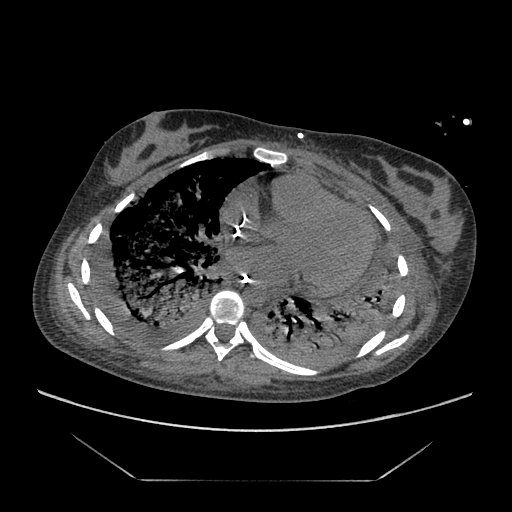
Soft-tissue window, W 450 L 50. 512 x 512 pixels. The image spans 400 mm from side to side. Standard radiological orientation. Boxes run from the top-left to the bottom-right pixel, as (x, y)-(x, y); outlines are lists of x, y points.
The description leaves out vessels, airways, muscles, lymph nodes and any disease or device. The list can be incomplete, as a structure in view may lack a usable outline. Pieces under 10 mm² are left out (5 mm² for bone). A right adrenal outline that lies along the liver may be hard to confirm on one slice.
Axial CT image, girl aged 15.
Structures:
Right breast at outline (170, 110) (209, 110) (238, 115) (248, 121) (248, 133) (244, 137) (210, 143) (160, 163) (115, 191) (99, 187) (90, 175) (90, 168) (105, 142) (133, 122). The right lung is at outline (226, 157) (250, 158) (262, 162) (266, 168) (240, 182) (226, 195) (218, 209) (219, 228) (216, 233) (208, 236) (202, 224) (197, 227) (193, 236) (207, 249) (205, 252) (190, 259) (185, 266) (174, 264) (173, 259) (166, 255) (159, 259) (162, 265) (156, 268) (150, 265) (136, 267) (127, 259) (115, 261) (110, 228) (123, 210) (177, 170) (204, 160). Spinal canal: (215, 323)-(234, 341). Heart at outline (271, 171) (291, 171) (319, 180) (358, 204) (370, 216) (375, 231) (373, 255) (363, 274) (347, 289) (325, 297) (309, 298) (261, 283) (246, 267) (229, 268) (224, 263) (220, 213) (225, 199) (241, 183). The esophagus is at (232, 270)-(253, 288). The left breast is at outline (345, 134) (373, 138) (425, 158) (439, 165) (457, 182) (470, 205) (474, 221) (475, 247) (468, 262) (452, 266) (432, 256) (397, 206) (379, 188) (339, 159) (335, 145). Skeleton: outline (69, 284) (71, 284) (76, 289) (81, 303) (89, 315) (87, 318) (73, 301) (68, 289); (81, 261)-(89, 282); (88, 225)-(101, 242); outline (97, 309) (107, 318) (111, 324) (111, 333) (104, 328) (96, 317); (116, 194)-(133, 211); outline (207, 318) (210, 318) (212, 321) (213, 332) (217, 339) (213, 344) (208, 341) (206, 338) (207, 333) (204, 332) (185, 345) (174, 349) (166, 348) (170, 344) (184, 338) (195, 331); (184, 153)-(206, 164); (210, 291)-(243, 323); (214, 346)-(229, 359); outline (240, 322) (245, 323) (250, 333) (257, 342) (271, 354) (288, 363) (312, 370) (314, 373) (310, 375) (303, 375) (291, 373) (279, 367) (276, 367) (257, 357) (254, 353) (252, 344) (246, 339) (233, 346) (230, 341) (234, 336) (238, 324); (255, 148)-(285, 164); outline (380, 332) (383, 332) (384, 334) (381, 341) (368, 352) (363, 355) (360, 355) (360, 350) (364, 344); (371, 207)-(389, 229); outline (403, 336) (407, 337) (398, 346) (388, 349) (381, 353) (377, 352) (393, 340); (393, 296)-(404, 315); (398, 256)-(407, 275). The outer skin contour is at outline (180, 109) (219, 110) (277, 126) (366, 136) (428, 158) (449, 172) (462, 187) (473, 211) (475, 258) (463, 301) (437, 342) (407, 370) (388, 381) (330, 399) (299, 403) (234, 401) (154, 389) (93, 367) (54, 346) (36, 321) (32, 295) (42, 255) (74, 193) (99, 150) (116, 132) (153, 112).